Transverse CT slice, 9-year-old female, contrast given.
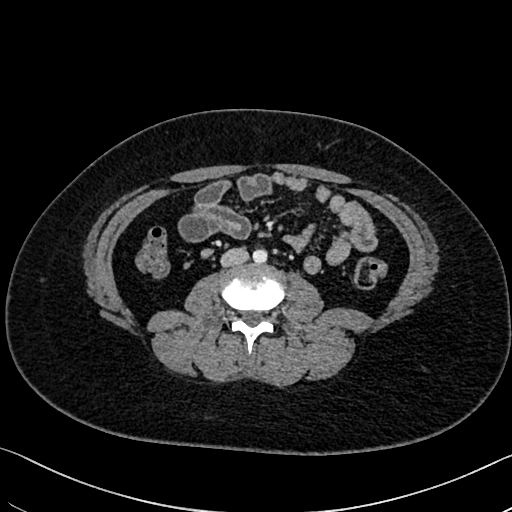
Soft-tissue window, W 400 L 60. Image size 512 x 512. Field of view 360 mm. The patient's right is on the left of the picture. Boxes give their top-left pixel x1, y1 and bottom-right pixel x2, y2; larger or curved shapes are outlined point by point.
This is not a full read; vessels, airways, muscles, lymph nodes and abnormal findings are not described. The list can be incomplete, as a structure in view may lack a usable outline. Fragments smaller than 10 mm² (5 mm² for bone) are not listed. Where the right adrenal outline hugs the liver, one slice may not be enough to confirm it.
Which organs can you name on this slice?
Large intestine and small intestine.
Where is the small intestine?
Outline [221, 180, 229, 181, 230, 186, 219, 200, 219, 203, 244, 215, 250, 221, 251, 230, 249, 235, 245, 239, 237, 239, 223, 231, 217, 231, 201, 241, 185, 239, 178, 229, 178, 223, 184, 215, 191, 211, 194, 205, 194, 195, 202, 188]; outline [275, 172, 279, 172, 292, 177, 306, 179, 309, 182, 309, 186, 306, 189, 299, 191, 293, 190, 284, 184, 274, 182, 270, 193, 259, 195, 247, 201, 240, 196, 237, 186, 238, 178, 241, 176, 251, 176, 257, 173, 271, 175]; outline [312, 222, 315, 222, 317, 226, 304, 249, 300, 253, 297, 253, 290, 244, 283, 240, 282, 236, 283, 234, 297, 236, 304, 230, 307, 225]; x1=302 y1=255 x2=321 y2=274; outline [319, 185, 322, 185, 335, 195, 341, 194, 348, 202, 353, 199, 357, 200, 371, 213, 379, 232, 374, 250, 363, 253, 352, 249, 347, 257, 336, 265, 326, 260, 328, 250, 340, 236, 341, 221, 336, 212, 316, 197, 315, 193].
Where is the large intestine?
At x1=135 y1=226 x2=170 y2=279; x1=352 y1=257 x2=387 y2=290.
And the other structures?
Bones: x1=222 y1=278 x2=283 y2=309; outline [239, 320, 250, 327, 255, 327, 261, 322, 268, 322, 271, 324, 273, 328, 271, 331, 264, 331, 260, 333, 253, 341, 251, 349, 249, 349, 244, 334, 239, 330, 232, 329, 232, 324]
Skin surface: outline [228, 108, 303, 112, 372, 130, 428, 167, 478, 219, 497, 251, 510, 288, 511, 349, 497, 383, 465, 419, 433, 437, 398, 447, 333, 455, 261, 453, 155, 443, 107, 433, 57, 410, 25, 381, 10, 353, 3, 309, 14, 263, 37, 219, 87, 166, 126, 138, 171, 118]